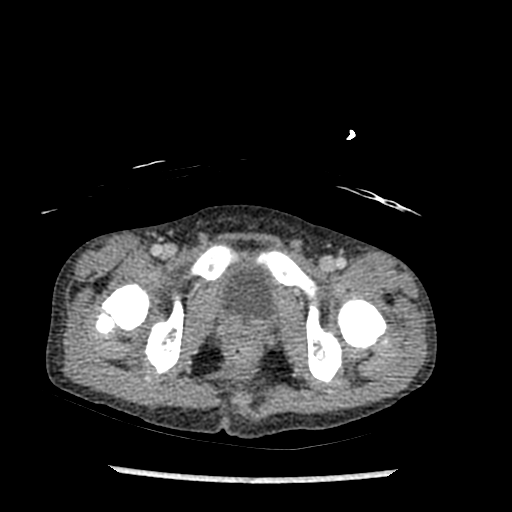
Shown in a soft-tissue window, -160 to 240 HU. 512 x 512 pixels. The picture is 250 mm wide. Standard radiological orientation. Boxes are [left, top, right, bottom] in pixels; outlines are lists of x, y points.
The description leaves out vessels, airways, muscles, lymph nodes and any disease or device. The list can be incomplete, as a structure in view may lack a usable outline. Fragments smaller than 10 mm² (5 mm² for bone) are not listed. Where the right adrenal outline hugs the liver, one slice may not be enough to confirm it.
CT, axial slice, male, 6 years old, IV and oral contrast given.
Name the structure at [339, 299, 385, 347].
Left proximal femur.
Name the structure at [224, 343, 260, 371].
Rectum.
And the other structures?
- Urinary bladder: outline 244,264 261,268 269,275 276,311 276,315 272,319 265,320 247,315 222,317 218,314 217,306 229,274 235,268; about 6.1 cm² on this slice
- Prostate: [220, 320, 269, 339]; about 2.0 cm² on this slice
- Right proximal femur: [95, 284, 147, 333]; about 4.3 cm² on this slice
- Other bones: outline 175,302 180,304 183,313 179,356 171,367 158,373 155,366 147,358 145,350 152,328 157,323 168,320 174,309; [193, 246, 231, 280]; outline 274,251 287,256 312,282 314,289 312,295 298,285 286,285 279,282 268,265 268,262 266,260 258,259 262,254 268,254; [306, 306, 341, 381]
- Outer skin contour: outline 222,204 254,204 287,212 376,246 406,264 423,285 435,318 437,353 425,381 392,405 356,421 330,429 295,430 255,439 160,427 91,403 57,386 46,366 50,310 58,275 74,252 104,234 160,224